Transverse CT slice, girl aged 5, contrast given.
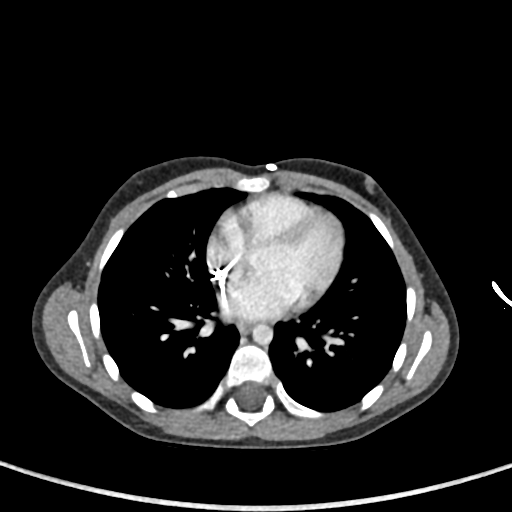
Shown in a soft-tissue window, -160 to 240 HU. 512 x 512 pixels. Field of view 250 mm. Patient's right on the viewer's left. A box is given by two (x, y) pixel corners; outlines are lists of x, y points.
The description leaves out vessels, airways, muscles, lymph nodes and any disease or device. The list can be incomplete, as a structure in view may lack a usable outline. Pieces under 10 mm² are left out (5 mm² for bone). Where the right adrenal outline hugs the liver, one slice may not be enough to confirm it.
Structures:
Spinal canal at outline (247, 381) (259, 383) (262, 385) (266, 392) (262, 404) (254, 409) (246, 409) (240, 406) (234, 396) (235, 390) (244, 382). Right lung: outline (221, 188) (236, 190) (243, 196) (219, 214) (205, 242) (205, 265) (215, 305) (206, 316) (197, 313) (193, 319) (166, 317) (170, 330) (160, 333) (158, 339) (164, 342) (173, 332) (195, 329) (192, 337) (197, 341) (209, 338) (219, 326) (232, 326) (239, 337) (225, 372) (202, 401) (185, 407) (163, 405) (123, 377) (108, 349) (98, 307) (102, 273) (130, 227) (155, 204) with a hole (192, 247) (196, 248) (197, 255) (190, 265) (193, 283) (185, 277) (183, 269) with a hole (190, 344) (196, 346) (196, 354) (183, 360) (181, 353); 47.1 cm². The left lung is at outline (312, 196) (339, 198) (365, 215) (389, 247) (405, 286) (405, 324) (389, 368) (359, 400) (332, 411) (314, 409) (292, 397) (276, 374) (270, 358) (276, 325) (280, 322) (299, 324) (301, 317) (326, 294) (345, 259) (347, 235) (344, 224) (330, 209) (311, 199) with a hole (331, 327) (346, 334) (344, 346) (330, 348) (335, 353) (332, 358) (323, 351) (323, 341) (319, 337) with a hole (296, 335) (304, 336) (316, 350) (311, 354) (314, 361) (310, 368) (305, 364) (307, 353) (293, 354); 36.8 cm². The heart is at outline (272, 194) (296, 196) (332, 214) (342, 231) (341, 258) (328, 286) (303, 311) (276, 320) (239, 319) (224, 310) (214, 289) (207, 264) (208, 241) (217, 222) (231, 206); 32.9 cm². The esophagus is at (239, 322)-(252, 335). Left nipple region: (365, 174)-(375, 194). Bones: outline (73, 311) (77, 315) (79, 334) (85, 349) (88, 364) (85, 362) (79, 340) (68, 322) (68, 315); (90, 306)-(99, 334); (101, 232)-(121, 264); (104, 356)-(117, 378); (132, 393)-(153, 411); (207, 390)-(220, 406); outline (267, 398) (271, 398) (273, 402) (272, 409) (268, 414) (253, 424) (250, 424) (233, 415) (229, 412) (226, 406) (230, 400) (233, 400) (237, 408) (241, 412) (248, 414) (256, 414) (263, 409); outline (246, 346) (254, 346) (259, 348) (266, 355) (270, 365) (269, 373) (264, 378) (258, 381) (253, 379) (246, 379) (239, 383) (230, 384) (228, 382) (228, 375) (232, 360) (236, 352) (240, 348); (239, 178)-(267, 191); outline (279, 385) (293, 401) (314, 411) (317, 415) (314, 417) (307, 417) (290, 411) (278, 395) (277, 387); (363, 387)-(381, 407); (372, 216)-(391, 243); (394, 346)-(405, 369); (406, 289)-(415, 316); outline (426, 333) (429, 333) (431, 336) (431, 344) (417, 364) (412, 375) (410, 376) (409, 372) (418, 354) (424, 335). Skin surface: outline (193, 156) (249, 164) (313, 158) (349, 166) (371, 177) (410, 226) (437, 272) (455, 313) (457, 353) (439, 388) (419, 405) (379, 429) (337, 447) (310, 451) (237, 452) (181, 448) (150, 440) (116, 421) (60, 380) (41, 358) (33, 338) (32, 316) (41, 291) (126, 180) (155, 164).